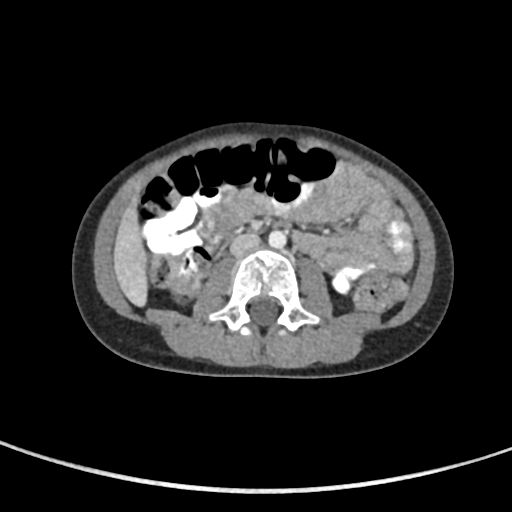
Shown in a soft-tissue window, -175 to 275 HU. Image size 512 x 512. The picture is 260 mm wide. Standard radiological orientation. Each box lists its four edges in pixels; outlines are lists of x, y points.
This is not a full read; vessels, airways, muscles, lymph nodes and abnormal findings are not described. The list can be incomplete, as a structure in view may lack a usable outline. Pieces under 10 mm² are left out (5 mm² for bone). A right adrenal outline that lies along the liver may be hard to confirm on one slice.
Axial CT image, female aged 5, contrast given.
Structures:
[{"structure": "liver", "location": ["left=114, top=195, right=146, bottom=306"]},
{"structure": "duodenum", "location": ["left=218, top=235, right=233, bottom=251"]},
{"structure": "small intestine", "location": ["outline (341, 161) (358, 165) (383, 184) (402, 210) (411, 227) (414, 244) (413, 264) (407, 271) (396, 273) (371, 269) (353, 281) (349, 292) (343, 295) (334, 289) (332, 277) (293, 244) (293, 229) (330, 237) (355, 232) (358, 218) (354, 212) (326, 222) (303, 222) (260, 214) (229, 231) (213, 250) (206, 244) (194, 243) (172, 255) (150, 250) (141, 234) (144, 222) (169, 214) (182, 199) (193, 196) (200, 188) (222, 185) (247, 188) (255, 194) (265, 195) (276, 204) (286, 205) (301, 197) (306, 184) (328, 181)"]},
{"structure": "large intestine", "location": ["outline (268, 136) (290, 137) (302, 147) (318, 145) (330, 149) (337, 159) (335, 171) (323, 181) (304, 183) (299, 196) (288, 203) (279, 203) (247, 186) (222, 183) (200, 186) (161, 216) (152, 219) (140, 217) (138, 207) (143, 187) (177, 157) (202, 148)", "outline (200, 245) (211, 251) (213, 260) (208, 276) (202, 282) (198, 295) (191, 302) (182, 305) (170, 296) (167, 289) (155, 288) (151, 285) (146, 261) (149, 253) (173, 257) (187, 248)", "left=353, top=270, right=409, bottom=312"]},
{"structure": "skeleton", "location": ["outline (260, 250) (275, 252) (290, 263) (297, 284) (300, 305) (319, 319) (316, 323) (303, 323) (294, 330) (278, 323) (284, 307) (278, 298) (264, 289) (246, 302) (244, 308) (249, 321) (238, 329) (232, 330) (224, 319) (210, 319) (211, 314) (223, 309) (230, 301) (240, 262)", "left=240, top=327, right=249, bottom=335"]},
{"structure": "outer skin contour", "location": ["outline (232, 121) (302, 124) (337, 132) (390, 159) (425, 191) (437, 208) (449, 236) (453, 284) (439, 325) (420, 348) (386, 367) (352, 375) (223, 377) (166, 371) (135, 363) (114, 353) (90, 331) (74, 296) (72, 254) (80, 222) (94, 197) (116, 173) (152, 148) (198, 128)"]}]